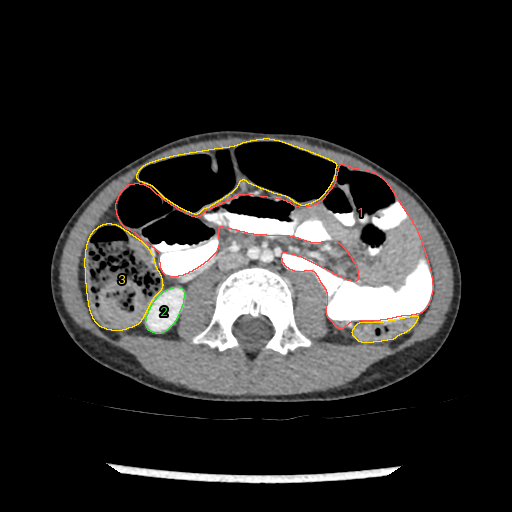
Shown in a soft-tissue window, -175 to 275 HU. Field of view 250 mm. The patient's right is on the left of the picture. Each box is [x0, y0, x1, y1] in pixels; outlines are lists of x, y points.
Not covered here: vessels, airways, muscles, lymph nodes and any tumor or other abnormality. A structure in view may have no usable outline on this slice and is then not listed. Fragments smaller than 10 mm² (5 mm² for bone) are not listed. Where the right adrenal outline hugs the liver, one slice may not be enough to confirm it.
Transverse CT slice, 6 y, male, IV contrast given.
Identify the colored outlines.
1: small intestine
2: right kidney
3: large intestine
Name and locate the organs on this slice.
Small intestine: outline 340,164 369,170 382,177 415,225 433,284 431,299 422,312 380,320 352,321 341,329 336,327 326,315 327,293 316,274 311,270 289,269 281,258 282,252 295,254 355,281 358,270 346,250 336,241 310,242 288,235 253,234 221,226 217,251 207,261 183,275 165,275 160,268 159,253 125,228 116,214 118,195 126,185 134,183 150,187 172,205 196,217 238,194 275,197 296,206 310,206 320,201 332,187; 54.7 cm²
Large intestine: outline 106,223 120,226 148,247 163,284 141,321 122,330 99,326 92,318 87,300 84,267 86,244 92,231; outline 263,138 279,140 335,162 335,175 325,193 311,203 300,205 243,179 231,193 194,214 173,204 151,185 136,178 143,165 161,158; outline 409,316 418,316 414,325 409,330 398,335 393,339 373,342 361,342 358,341 352,335 351,332 354,326 359,322 382,322; 40.3 cm²
Right kidney: outline 173,287 180,287 184,291 183,304 176,320 167,330 161,333 155,333 148,330 145,325 145,320 151,304 159,294; 3.0 cm²
Bones: outline 251,268 276,274 287,284 291,293 295,326 309,340 308,346 299,345 292,350 289,348 284,354 267,348 275,334 275,328 269,317 260,312 256,316 243,313 233,321 231,333 237,341 237,345 233,347 220,350 216,345 212,347 202,341 193,341 212,321 220,286 232,274
Skin surface: outline 233,130 306,134 344,148 410,188 432,211 457,259 460,297 447,337 421,367 381,389 343,399 210,401 173,395 126,377 96,361 70,336 54,302 51,268 58,239 75,211 108,178 166,146 196,135